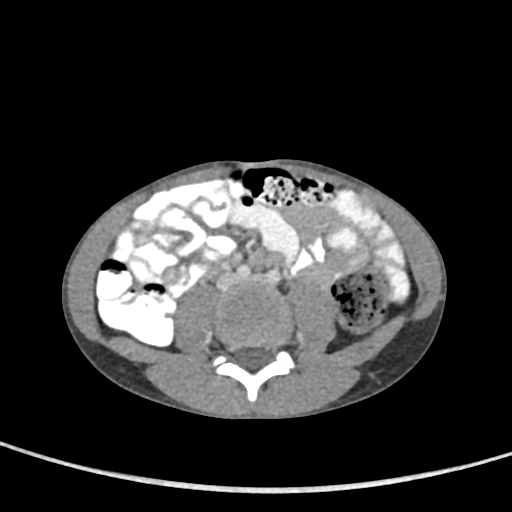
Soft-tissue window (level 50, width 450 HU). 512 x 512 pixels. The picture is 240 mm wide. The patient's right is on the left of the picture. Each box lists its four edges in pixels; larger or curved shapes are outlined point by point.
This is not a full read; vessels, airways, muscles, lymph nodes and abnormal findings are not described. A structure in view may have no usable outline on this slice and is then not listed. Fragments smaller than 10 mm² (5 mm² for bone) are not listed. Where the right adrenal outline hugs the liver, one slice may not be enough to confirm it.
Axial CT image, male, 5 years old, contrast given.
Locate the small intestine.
Outline (220, 178) (238, 181) (258, 203) (273, 210) (299, 204) (316, 208) (331, 202) (344, 189) (359, 192) (377, 208) (399, 241) (407, 267) (407, 299) (401, 305) (390, 302) (388, 277) (373, 261) (334, 279) (318, 267) (290, 277) (277, 268) (262, 269) (240, 263) (215, 279) (200, 279) (178, 298) (161, 301) (141, 289) (128, 264) (136, 246) (136, 234) (129, 222) (137, 206) (159, 190); about 48.5 cm² on this slice.
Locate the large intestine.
Outline (125, 225) (131, 228) (134, 235) (134, 247) (127, 266) (136, 286) (160, 302) (177, 302) (173, 336) (165, 347) (145, 343) (128, 332) (111, 328) (98, 312) (98, 268) (113, 239); outline (262, 165) (279, 166) (325, 178) (337, 185) (338, 193) (321, 205) (309, 206) (299, 203) (282, 207) (268, 207) (250, 194) (240, 181) (232, 179) (228, 175) (230, 170) (235, 167); outline (370, 263) (373, 263) (387, 278) (387, 308) (381, 320) (372, 329) (362, 334) (354, 334) (346, 330) (336, 319) (329, 302) (329, 289) (339, 278); about 25.5 cm² on this slice.
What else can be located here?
Skeleton: outline (280, 352) (285, 352) (291, 358) (293, 366) (286, 374) (273, 375) (265, 380) (257, 389) (256, 398) (253, 401) (248, 399) (246, 387) (240, 381) (229, 375) (219, 374) (216, 370) (221, 365) (219, 363) (214, 365) (214, 361) (218, 357) (222, 356) (225, 358) (225, 363) (232, 363) (250, 375) (255, 375) (267, 365) (275, 361) (277, 355)
Outer skin contour: outline (285, 161) (318, 164) (373, 186) (412, 214) (434, 241) (445, 269) (445, 302) (435, 335) (418, 362) (387, 388) (355, 403) (312, 415) (266, 420) (225, 419) (191, 413) (136, 395) (102, 374) (74, 340) (62, 305) (66, 266) (87, 229) (125, 196) (183, 168) (206, 162) (260, 167)